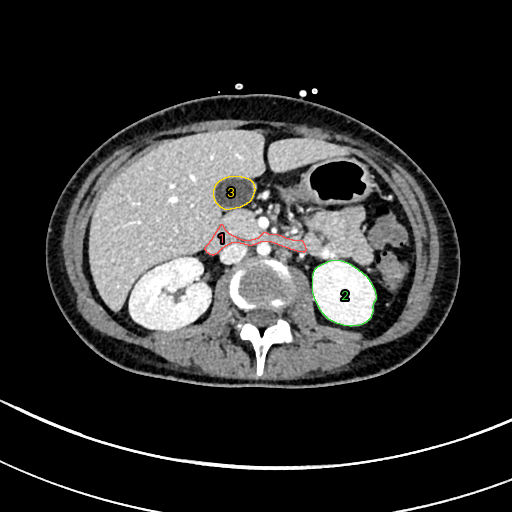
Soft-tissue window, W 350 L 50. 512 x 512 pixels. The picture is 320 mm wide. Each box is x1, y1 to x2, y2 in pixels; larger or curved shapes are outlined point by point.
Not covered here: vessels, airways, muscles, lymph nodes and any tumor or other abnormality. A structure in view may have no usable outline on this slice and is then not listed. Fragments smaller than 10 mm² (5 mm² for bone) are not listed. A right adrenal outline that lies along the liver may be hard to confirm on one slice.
Axial CT, girl, 16 years old, contrast given.
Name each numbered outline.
1: duodenum
2: left kidney
3: gallbladder
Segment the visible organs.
Liver: outline [230, 129, 263, 135, 264, 171, 252, 177, 227, 174, 218, 178, 211, 188, 211, 196, 221, 212, 221, 219, 205, 245, 197, 251, 156, 263, 144, 270, 129, 287, 119, 309, 114, 311, 101, 297, 89, 263, 90, 224, 102, 193, 122, 171, 154, 148, 185, 136]; outline [289, 138, 314, 138, 337, 145, 349, 153, 317, 159, 291, 169, 275, 172, 271, 169, 268, 162, 268, 147, 274, 141]. Right kidney: outline [180, 257, 194, 257, 202, 263, 202, 273, 192, 282, 205, 282, 210, 286, 209, 306, 194, 321, 177, 329, 156, 330, 136, 323, 128, 312, 128, 301, 135, 283, 148, 270]. The duodenum is at outline [220, 224, 222, 224, 230, 234, 243, 240, 257, 238, 263, 232, 266, 232, 269, 234, 278, 234, 293, 240, 302, 240, 306, 250, 304, 252, 297, 251, 270, 241, 261, 241, 252, 245, 239, 242, 232, 242, 223, 247, 217, 253, 212, 255, 206, 252, 204, 248, 212, 238]. The gallbladder is at outline [228, 176, 241, 176, 248, 178, 253, 182, 255, 190, 249, 202, 240, 207, 230, 209, 224, 209, 215, 202, 213, 197, 214, 186, 219, 180]. Pancreas at outline [235, 209, 247, 209, 253, 213, 257, 225, 261, 230, 257, 236, 251, 238, 243, 238, 233, 234, 226, 228, 223, 220, 224, 216, 229, 211]. Spinal canal at outline [256, 308, 266, 308, 274, 311, 276, 315, 275, 322, 267, 326, 252, 324, 247, 317, 248, 313, 252, 309]. The stomach is at outline [342, 157, 356, 160, 366, 167, 371, 190, 363, 199, 331, 204, 320, 204, 310, 200, 286, 203, 282, 199, 282, 191, 298, 185, 313, 164]. Small intestine: outline [358, 204, 362, 205, 365, 210, 365, 219, 360, 224, 360, 230, 373, 250, 373, 260, 367, 265, 359, 265, 350, 259, 323, 259, 310, 255, 304, 240, 309, 230, 303, 223, 302, 216, 323, 208, 338, 210, 345, 206]. Left kidney at outline [330, 260, 341, 260, 351, 264, 366, 275, 371, 282, 376, 299, 373, 303, 371, 317, 366, 322, 359, 325, 343, 325, 328, 319, 319, 309, 312, 293, 312, 275, 317, 266]. Large intestine at outline [380, 204, 386, 205, 394, 212, 397, 222, 408, 233, 408, 239, 403, 245, 396, 247, 393, 247, 389, 243, 385, 245, 387, 250, 395, 252, 409, 264, 407, 278, 396, 295, 392, 295, 382, 284, 381, 275, 375, 263, 376, 251, 367, 238, 367, 234, 373, 225, 372, 213, 375, 207]. Skeleton at outline [239, 266, 244, 268, 246, 271, 239, 281, 237, 293, 248, 304, 253, 305, 253, 307, 251, 308, 244, 308, 238, 306, 230, 295, 232, 276, 235, 273, 235, 268]; outline [278, 320, 283, 320, 288, 324, 291, 339, 290, 341, 276, 342, 270, 345, 265, 354, 263, 371, 260, 375, 258, 375, 256, 352, 251, 341, 249, 339, 242, 339, 240, 336, 241, 328, 245, 324, 249, 323, 257, 329, 259, 336, 262, 337, 264, 335, 264, 332, 269, 327, 274, 326, 278, 322]; x1=265 y1=260 x2=287 y2=275; x1=272 y1=300 x2=282 y2=306. Outer skin contour: outline [219, 94, 300, 98, 346, 114, 390, 140, 431, 181, 449, 211, 457, 234, 459, 280, 441, 326, 404, 363, 375, 377, 324, 387, 212, 387, 123, 369, 101, 357, 70, 326, 54, 298, 46, 271, 46, 234, 62, 191, 86, 159, 123, 128, 167, 108].